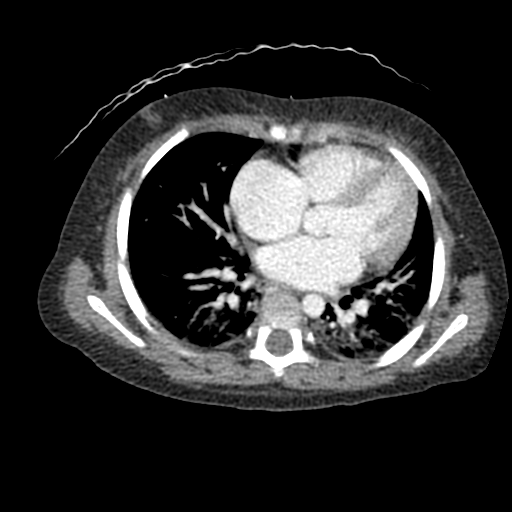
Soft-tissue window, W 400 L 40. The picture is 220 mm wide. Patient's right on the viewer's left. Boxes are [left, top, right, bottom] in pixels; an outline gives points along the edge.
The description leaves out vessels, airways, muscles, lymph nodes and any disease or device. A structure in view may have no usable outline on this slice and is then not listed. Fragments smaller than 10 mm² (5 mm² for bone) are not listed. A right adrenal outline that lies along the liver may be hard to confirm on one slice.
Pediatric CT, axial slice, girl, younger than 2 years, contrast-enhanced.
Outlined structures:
Vertebral canal: [265, 330, 292, 357]
Right lung: outline 212,131 255,138 262,144 238,170 226,207 234,228 225,236 232,247 246,256 247,270 241,276 229,267 216,270 214,274 219,281 219,292 209,304 213,311 226,307 233,311 244,308 253,313 253,319 228,340 203,346 173,334 142,300 131,274 128,230 134,198 152,168 176,145 196,134
Left lung: outline 421,200 429,211 433,232 431,281 427,299 407,331 397,341 379,350 367,348 361,341 362,320 368,315 376,297 389,287 383,281 372,287 370,284 385,275 405,249
Heart: outline 322,145 362,146 393,158 413,182 417,196 413,228 396,261 384,272 337,291 285,281 261,269 242,240 229,201 235,177 256,153 275,147
Esophagus: [257, 280, 293, 294]
Right nipple area: [138, 105, 165, 132]
Bone: outline 88,296 95,296 98,298 104,304 109,312 129,332 141,340 143,345 139,346 135,344 108,319 96,311 90,305 88,301; [117, 193, 131, 259]; outline 119,263 122,264 127,271 131,283 145,311 146,314 144,317 151,329 144,325 134,313 124,295 118,275; outline 183,129 187,132 187,134 181,140 173,145 143,176 142,172 147,162 154,153 168,140; outline 266,312 270,316 278,313 281,316 284,316 286,312 293,312 290,313 288,317 298,317 291,327 300,331 301,348 310,358 307,361 296,361 283,367 280,375 276,375 273,368 262,359 253,358 250,356 251,351 256,347 259,329 263,326 269,326 271,324 268,318 265,316 with a hole 271,326 283,328 288,327 290,329 289,331 292,337 294,348 284,356 276,357 268,352 264,346 264,342; [270, 126, 286, 139]; [292, 128, 299, 138]; outline 421,325 423,327 419,336 403,355 385,365 377,365 388,350 415,328; outline 390,148 393,148 402,153 417,168 428,188 430,196 429,202 398,159 392,153; outline 461,314 464,314 467,317 465,325 449,337 422,363 417,365 415,362 437,342 452,322; outline 439,238 441,239 444,252 444,275 441,289 437,299 430,307 429,299 432,284 434,254 436,243
Body surface (skin): outline 207,86 296,98 374,98 412,112 443,137 461,163 510,270 510,303 491,354 476,374 416,393 352,405 299,411 245,410 173,399 131,385 101,369 47,328 38,306 40,283 70,206 94,158 118,126 144,104 166,94